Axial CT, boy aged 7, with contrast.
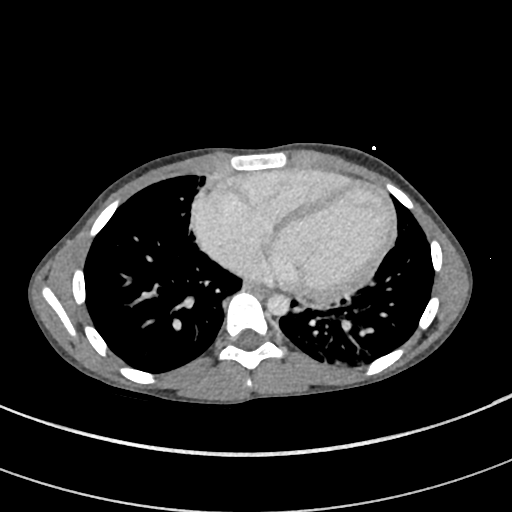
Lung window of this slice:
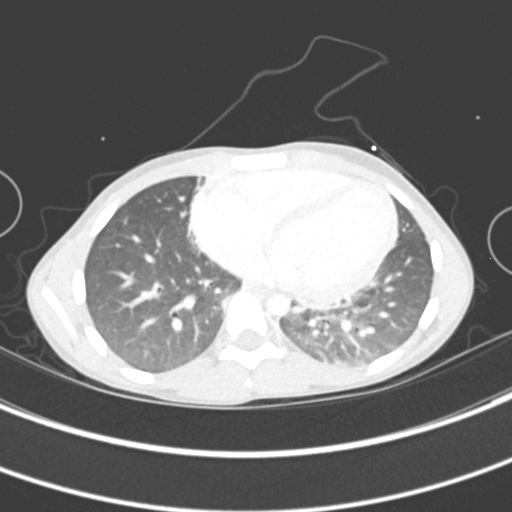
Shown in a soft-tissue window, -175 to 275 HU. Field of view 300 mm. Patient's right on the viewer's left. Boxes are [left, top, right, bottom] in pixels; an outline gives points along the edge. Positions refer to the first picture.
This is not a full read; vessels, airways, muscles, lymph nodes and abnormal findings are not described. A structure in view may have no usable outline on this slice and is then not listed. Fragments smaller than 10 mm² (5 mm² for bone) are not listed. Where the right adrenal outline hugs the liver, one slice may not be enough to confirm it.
On this slice:
- Right lung: outline 178,176 196,176 199,182 202,181 195,188 191,200 187,234 201,252 239,279 241,284 222,298 222,321 208,347 177,367 153,373 127,363 99,333 86,304 84,266 97,234 129,198 152,184 with a hole 123,273 132,277 127,286 124,285 with a hole 155,282 160,285 156,298 132,307 128,305 with a hole 187,295 195,297 193,307 171,313 170,310 with a hole 174,317 182,322 178,332 171,327
- Heart: outline 278,169 334,172 367,182 384,192 393,206 395,230 385,253 370,273 339,291 295,291 243,277 205,251 194,228 194,211 205,190 228,176
- Spinal canal: outline 244,330 252,330 259,336 260,342 255,349 244,350 238,346 236,339 238,335
- Esophagus: [250, 283, 269, 292]
- Left lung: outline 396,201 411,213 425,235 433,268 431,291 417,326 401,344 369,360 357,357 343,360 324,355 320,359 314,358 285,334 280,327 281,318 309,310 313,316 307,324 314,338 319,334 318,328 323,321 336,321 359,348 350,334 354,324 347,315 350,310 358,311 353,302 363,290 376,284 376,273 396,244 with a hole 360,324 371,326 374,332 361,338 357,334
- Bones: outline 44,288 48,288 61,305 73,327 75,332 74,335 72,335 67,330 56,311 44,297 42,293; outline 77,270 79,270 83,275 85,292 84,299 80,303 78,303 75,300 72,291 72,280; outline 86,327 93,328 105,343 106,346 104,355 98,353 90,343 85,332; outline 115,201 117,201 117,205 111,216 104,225 95,234 92,235 90,232 98,216 110,204; outline 122,368 130,368 148,373 151,375 153,381 151,383 135,382 127,378 120,371; outline 267,341 272,343 281,350 281,356 264,358 253,368 247,368 234,359 220,358 220,353 222,350 229,345 249,352 257,349; outline 242,292 252,295 259,302 267,327 264,334 261,334 250,327 246,327 240,330 234,336 229,333 227,329 228,307 232,299; outline 276,153 282,153 285,156 285,163 280,167 270,167 259,170 245,170 237,169 231,163 232,158 237,156; outline 397,350 401,350 402,353 393,363 377,373 367,373 369,367 374,361; [387, 184, 412, 207]; outline 433,298 436,298 438,300 437,311 430,323 425,328 422,328 420,325 420,319 428,303; [431, 241, 442, 270]
- Skin surface: outline 301,142 346,146 380,159 429,204 458,241 471,269 471,294 456,326 430,354 394,375 365,385 307,395 262,397 231,405 203,405 170,401 106,385 78,370 53,348 32,313 28,297 30,280 44,256 110,185 143,164 178,152 202,148 268,148